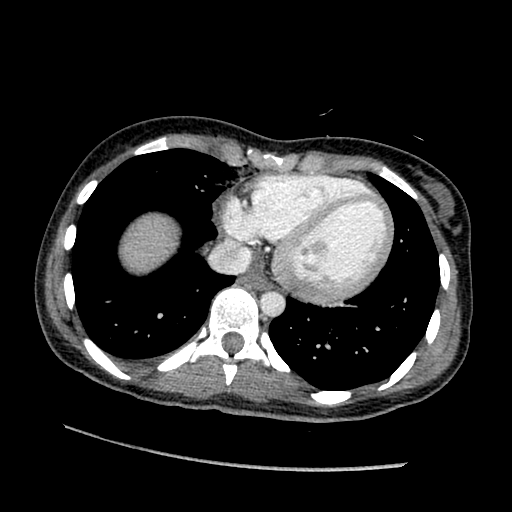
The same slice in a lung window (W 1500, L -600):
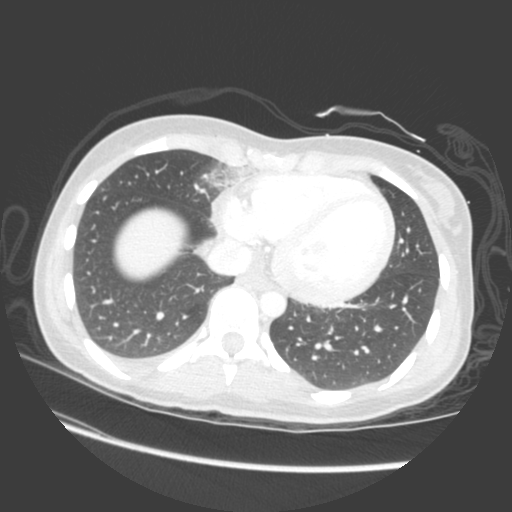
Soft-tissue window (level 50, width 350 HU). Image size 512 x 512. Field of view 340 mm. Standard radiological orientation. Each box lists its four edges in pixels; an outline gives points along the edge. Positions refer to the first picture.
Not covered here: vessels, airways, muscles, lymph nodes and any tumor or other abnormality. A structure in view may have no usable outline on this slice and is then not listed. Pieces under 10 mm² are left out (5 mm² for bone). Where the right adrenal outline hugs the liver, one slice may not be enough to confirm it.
CT, axial slice, girl, 16 years old, with intravenous contrast.
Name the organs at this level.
Spinal canal, right lung, left lung, heart, esophagus, left breast and liver.
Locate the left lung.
Outline (371, 175) (392, 184) (417, 205) (437, 253) (439, 284) (423, 334) (388, 375) (345, 389) (325, 389) (311, 383) (283, 359) (270, 338) (270, 325) (285, 312) (289, 299) (322, 310) (364, 308) (352, 299) (366, 291) (385, 268) (396, 233) (392, 210) (372, 182) with a hole (327, 339) (332, 346) (330, 351) (314, 347) (318, 341) (322, 343); 68.5 cm².
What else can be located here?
Spinal canal: left=221, top=332, right=243, bottom=352
Right lung: outline (175, 148) (207, 154) (227, 167) (227, 174) (219, 184) (221, 190) (211, 204) (210, 220) (215, 235) (195, 251) (213, 271) (232, 276) (233, 282) (214, 294) (202, 324) (176, 348) (151, 357) (120, 357) (102, 349) (91, 339) (76, 307) (71, 268) (78, 221) (97, 186) (119, 165) (135, 156) with a hole (148, 210) (164, 211) (175, 217) (183, 227) (182, 244) (178, 253) (157, 271) (141, 278) (133, 277) (118, 263) (117, 240) (135, 216); 97.1 cm²
Heart: outline (261, 173) (318, 173) (352, 178) (382, 197) (393, 220) (393, 238) (385, 262) (368, 285) (351, 296) (334, 301) (302, 301) (277, 284) (271, 267) (272, 249) (264, 244) (250, 247) (250, 262) (242, 273) (223, 273) (210, 266) (208, 255) (225, 235) (219, 219) (222, 198) (241, 180); 79.2 cm²
Esophagus: left=238, top=272, right=270, bottom=290; 2.0 cm²
Left breast: outline (361, 140) (384, 144) (416, 156) (443, 174) (465, 202) (470, 225) (468, 243) (461, 246) (449, 244) (422, 193) (409, 179) (386, 162) (357, 153) (355, 145); 16.8 cm²
Liver: outline (149, 214) (159, 214) (171, 220) (180, 233) (180, 244) (166, 260) (156, 267) (146, 271) (133, 271) (122, 259) (120, 245) (128, 229) (136, 221); 11.4 cm²
Bones: left=64, top=225, right=75, bottom=249; left=64, top=274, right=74, bottom=308; outline (91, 181) (96, 182) (94, 189) (85, 201) (82, 203) (78, 203) (77, 198) (80, 192); outline (87, 339) (92, 342) (122, 373) (128, 376) (129, 378) (120, 378) (99, 364) (86, 349) (84, 341); outline (162, 138) (165, 139) (166, 148) (147, 151) (144, 153) (135, 152) (142, 146); outline (231, 288) (242, 289) (253, 298) (258, 315) (255, 342) (267, 357) (267, 350) (261, 342) (261, 336) (265, 332) (289, 371) (280, 371) (271, 364) (267, 365) (261, 358) (236, 359) (234, 356) (244, 344) (243, 336) (237, 331) (227, 331) (221, 338) (221, 346) (228, 355) (226, 358) (215, 354) (200, 354) (193, 361) (189, 359) (171, 370) (158, 369) (160, 364) (187, 345) (194, 342) (197, 347) (210, 336) (209, 320) (212, 305) (219, 294); left=199, top=328, right=206, bottom=337; left=223, top=364, right=236, bottom=384; left=264, top=154, right=269, bottom=158; left=272, top=156, right=282, bottom=165; left=311, top=391, right=350, bottom=404; outline (412, 353) (415, 353) (415, 359) (406, 373) (390, 386) (383, 389) (379, 389) (382, 385) (386, 384) (390, 380) (392, 374); outline (384, 167) (404, 181) (415, 193) (416, 197) (413, 197) (384, 176) (382, 176) (380, 174); left=426, top=310, right=440, bottom=343; left=439, top=254, right=450, bottom=288
Skin surface: outline (164, 116) (213, 118) (279, 140) (294, 141) (316, 136) (372, 140) (418, 156) (443, 173) (461, 194) (471, 229) (473, 306) (469, 344) (454, 375) (429, 397) (389, 413) (362, 421) (313, 425) (243, 417) (209, 409) (157, 405) (99, 385) (65, 364) (46, 341) (34, 300) (36, 261) (46, 226) (71, 176) (99, 143) (126, 126)